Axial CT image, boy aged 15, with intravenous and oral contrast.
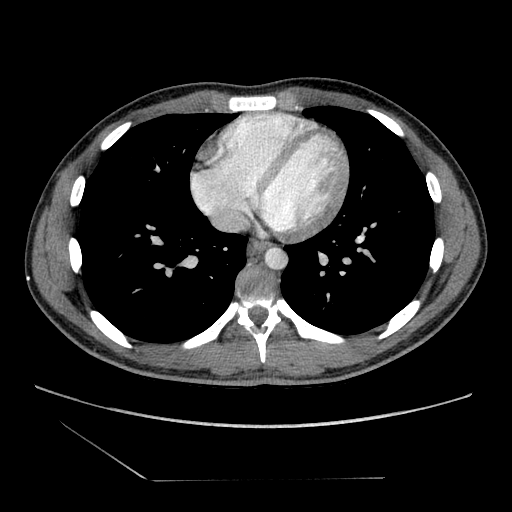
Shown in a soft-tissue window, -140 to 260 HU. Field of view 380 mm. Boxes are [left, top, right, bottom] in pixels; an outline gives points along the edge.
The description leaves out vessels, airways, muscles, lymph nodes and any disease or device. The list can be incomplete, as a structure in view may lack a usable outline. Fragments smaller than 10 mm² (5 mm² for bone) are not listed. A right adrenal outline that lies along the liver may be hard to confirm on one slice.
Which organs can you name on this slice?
Right lung, heart, esophagus, spinal canal and left lung.
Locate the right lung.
Outline 168,114 233,115 232,119 214,129 197,148 189,169 189,194 211,226 219,232 243,236 246,241 245,263 235,275 233,294 225,310 202,331 185,339 163,343 126,334 98,310 84,285 82,248 78,236 84,189 102,156 135,126 with a hole 156,162 160,167 159,174 151,170 with a hole 145,223 156,227 153,233 162,237 163,246 147,245 150,232 with a hole 189,253 200,259 198,264 191,270 177,268 170,278 151,266 160,261 172,267 with a hole 136,287 143,289 132,294 131,291; 143.1 cm².
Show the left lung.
Outline 317,106 335,106 367,114 392,132 404,144 423,176 433,209 433,242 427,270 415,294 386,321 359,333 336,333 307,321 282,294 282,274 290,260 285,248 304,242 326,229 342,208 350,183 350,159 344,141 334,129 305,112 with a hole 373,221 378,224 368,230 361,245 368,248 377,260 374,264 355,250 357,245 353,242 361,228 with a hole 318,250 328,255 330,260 325,267 317,262 with a hole 345,255 352,259 349,266 341,262 with a hole 327,291 330,293 331,303 325,302; 113.7 cm².
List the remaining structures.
- Heart: outline 258,111 289,113 316,122 336,134 346,151 349,171 341,205 324,228 301,241 283,243 247,233 222,231 212,225 191,193 191,169 206,139 240,115; 91.5 cm²
- Esophagus: [247, 239, 266, 254]; 1.4 cm²
- Spinal canal: [248, 306, 267, 322]
- Bones: [69, 238, 81, 271]; [70, 176, 84, 205]; outline 93,311 98,312 115,327 123,335 125,340 130,345 130,347 120,345 103,333 94,323 91,317 91,313; outline 128,122 129,126 126,130 111,145 104,149 102,148 101,144 104,139 116,128; outline 235,302 243,308 245,307 244,302 249,302 253,304 251,307 248,307 246,309 248,317 253,323 253,325 250,326 249,329 247,329 244,325 238,323 239,314 236,311 213,339 194,347 187,347 185,345 187,341 209,328 220,318 228,309 229,306; [229, 96, 275, 111]; outline 262,300 270,300 270,307 274,306 278,300 283,300 303,320 312,326 336,335 341,340 335,343 328,343 303,337 298,332 292,320 278,310 276,313 280,320 274,325 268,334 265,341 265,360 262,361 260,359 258,345 254,337 255,334 263,334 268,329 266,325 263,325 268,316 268,309 256,302; outline 369,110 374,110 392,119 400,127 402,134 399,135 392,131 372,115 369,112; outline 413,301 417,301 419,303 415,313 400,328 389,335 381,338 380,335 388,328 391,319; [426, 173, 441, 202]; [430, 238, 444, 271]
- Skin surface: outline 308,76 351,82 394,102 422,122 442,142 465,174 481,209 487,251 481,274 457,312 423,343 376,369 332,383 289,388 272,384 251,388 210,387 147,379 106,365 65,336 32,297 26,281 24,256 36,205 68,151 103,118 125,104 162,88 195,82 251,86